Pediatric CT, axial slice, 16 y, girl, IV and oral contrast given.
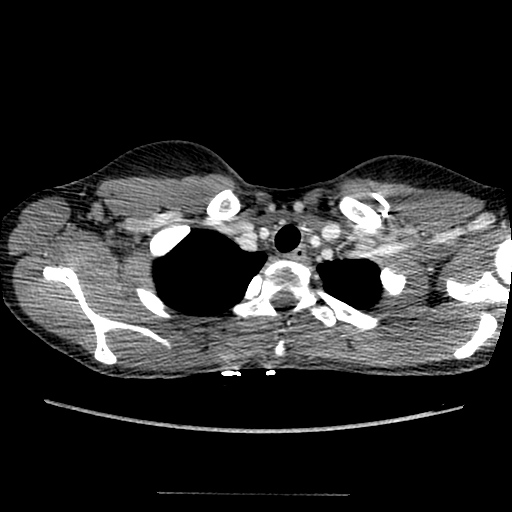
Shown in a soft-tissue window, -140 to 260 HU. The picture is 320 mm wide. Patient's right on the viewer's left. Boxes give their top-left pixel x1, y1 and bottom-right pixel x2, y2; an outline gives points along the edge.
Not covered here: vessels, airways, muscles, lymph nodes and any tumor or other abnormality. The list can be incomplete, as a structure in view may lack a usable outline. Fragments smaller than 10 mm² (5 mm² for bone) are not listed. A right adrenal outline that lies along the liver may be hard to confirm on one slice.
On this slice:
| Organ or tissue | Where |
|---|---|
| Spinal canal | x1=271 y1=290 x2=296 y2=308 |
| Right lung | outline [197, 230, 220, 234, 244, 252, 261, 252, 265, 256, 241, 298, 218, 313, 189, 313, 177, 309, 169, 305, 158, 290, 156, 263]; 24.9 cm² |
| Left lung | x1=318 y1=260 x2=379 y2=307; 8.9 cm² |
| Esophagus | x1=285 y1=248 x2=306 y2=260 |
| Right breast | outline [167, 141, 188, 142, 202, 146, 219, 158, 221, 168, 215, 172, 178, 177, 113, 176, 108, 171, 109, 166, 124, 154, 142, 146]; 12.4 cm² |
| Bones | outline [46, 266, 71, 268, 78, 279, 78, 283, 88, 307, 94, 313, 115, 322, 146, 328, 165, 340, 168, 345, 139, 331, 117, 327, 104, 332, 105, 343, 116, 357, 116, 360, 113, 363, 100, 361, 95, 357, 97, 341, 93, 324, 77, 303, 78, 300, 72, 291, 63, 282, 47, 280, 44, 277, 43, 270]; outline [138, 288, 150, 291, 158, 298, 163, 305, 162, 309, 168, 315, 168, 317, 159, 316, 148, 309, 142, 303, 138, 295]; x1=150 y1=225 x2=189 y2=255; x1=207 y1=189 x2=239 y2=219; outline [281, 260, 296, 262, 309, 269, 310, 275, 307, 288, 313, 293, 316, 299, 315, 302, 307, 307, 294, 310, 300, 299, 289, 287, 297, 286, 299, 278, 289, 267, 285, 266, 277, 269, 269, 278, 274, 281, 273, 283, 275, 285, 282, 286, 268, 300, 276, 313, 275, 315, 249, 314, 242, 316, 235, 312, 234, 308, 237, 305, 250, 301, 245, 296, 252, 279, 258, 275, 263, 281, 268, 277, 264, 272, 266, 269, 271, 264]; x1=275 y1=341 x2=283 y2=354; outline [319, 291, 343, 302, 363, 314, 375, 318, 376, 324, 371, 328, 362, 330, 361, 328, 349, 322, 336, 318, 335, 322, 332, 325, 326, 325, 312, 313, 313, 308, 320, 308, 324, 306, 330, 310, 332, 308, 320, 296, 318, 293]; outline [347, 196, 352, 197, 355, 200, 369, 206, 378, 215, 381, 221, 380, 227, 375, 228, 364, 225, 351, 217, 347, 217, 340, 209, 340, 203]; x1=380 y1=268 x2=405 y2=295; x1=447 y1=271 x2=508 y2=303; outline [483, 312, 493, 316, 496, 320, 497, 325, 494, 330, 496, 332, 493, 333, 491, 337, 488, 337, 470, 355, 461, 358, 456, 357, 454, 355, 454, 352, 457, 348, 461, 347, 472, 338, 473, 333, 477, 330, 479, 326, 481, 319, 480, 316]; x1=495 y1=237 x2=511 y2=283 |
| Skin surface | outline [164, 140, 200, 144, 217, 154, 244, 179, 272, 188, 292, 188, 319, 182, 370, 158, 401, 154, 429, 160, 497, 189, 510, 214, 511, 283, 510, 300, 487, 361, 473, 371, 449, 376, 253, 369, 178, 379, 132, 380, 96, 373, 48, 345, 13, 314, 1, 297, 1, 220, 36, 192, 82, 178, 133, 148] |